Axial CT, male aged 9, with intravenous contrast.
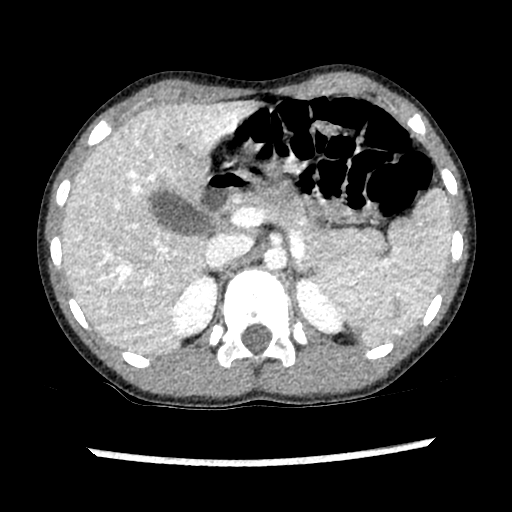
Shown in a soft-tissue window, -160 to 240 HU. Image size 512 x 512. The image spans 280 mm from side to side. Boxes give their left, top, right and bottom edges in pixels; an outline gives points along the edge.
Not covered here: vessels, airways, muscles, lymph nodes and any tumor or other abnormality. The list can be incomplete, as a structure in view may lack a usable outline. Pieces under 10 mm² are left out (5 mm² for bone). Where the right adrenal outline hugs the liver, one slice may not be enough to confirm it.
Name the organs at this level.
Spinal canal, liver, gallbladder, spleen, stomach, pancreas, duodenum, small intestine, large intestine, right kidney and left kidney.
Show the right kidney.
Outline (205, 275) (211, 276) (217, 287) (217, 298) (211, 318) (198, 332) (188, 337) (179, 337) (171, 328) (171, 311) (174, 302) (193, 280).
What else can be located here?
Spinal canal: outline (252, 323) (263, 324) (267, 326) (272, 333) (271, 340) (267, 347) (259, 355) (249, 350) (244, 345) (240, 337) (242, 330) (247, 325)
Liver: outline (233, 101) (256, 101) (258, 104) (211, 144) (205, 175) (195, 197) (166, 185) (150, 189) (146, 196) (147, 210) (163, 230) (183, 238) (205, 240) (206, 271) (183, 287) (169, 310) (169, 327) (180, 348) (170, 353) (144, 354) (108, 343) (81, 309) (68, 283) (64, 264) (64, 217) (80, 170) (107, 136) (141, 112) (177, 104)
Gallbladder: outline (160, 187) (168, 188) (179, 193) (212, 219) (215, 222) (212, 232) (205, 237) (182, 236) (162, 227) (153, 217) (148, 204) (149, 193)
Spleen: outline (437, 188) (445, 192) (452, 217) (450, 252) (441, 282) (427, 308) (410, 329) (388, 342) (366, 345) (356, 337) (339, 308) (310, 275) (325, 262) (387, 258) (391, 224) (401, 218) (410, 219) (419, 200)
Stomach: outline (247, 163) (260, 164) (270, 168) (273, 171) (272, 177) (267, 181) (260, 181) (255, 179) (248, 175) (242, 169) (243, 166)
Pancreas: outline (277, 185) (288, 186) (296, 193) (307, 220) (316, 228) (353, 228) (359, 231) (373, 228) (379, 231) (386, 243) (384, 253) (378, 256) (330, 259) (312, 269) (306, 269) (306, 241) (302, 233) (266, 221) (263, 209) (249, 205) (240, 206) (233, 211) (227, 223) (218, 218) (220, 211) (233, 196)
Duodenum: outline (226, 170) (241, 171) (251, 179) (263, 184) (263, 187) (245, 193) (232, 195) (214, 218) (197, 205) (195, 200) (210, 174)
Small intestine: outline (368, 148) (390, 153) (394, 157) (377, 165) (365, 176) (363, 193) (372, 205) (372, 214) (354, 224) (327, 227) (314, 225) (292, 184) (297, 167) (319, 159) (336, 162) (350, 160)
Large intestine: outline (319, 94) (358, 96) (379, 103) (402, 123) (411, 136) (413, 146) (429, 155) (434, 168) (433, 181) (409, 211) (384, 220) (365, 193) (368, 175) (379, 166) (394, 161) (396, 156) (392, 152) (365, 147) (346, 159) (319, 157) (309, 162) (286, 164) (262, 161) (232, 142) (232, 132) (237, 123) (261, 105)
Left kidney: outline (298, 280) (306, 280) (313, 283) (338, 310) (342, 319) (342, 324) (336, 332) (325, 333) (320, 331) (304, 317) (296, 297) (296, 283)
Skeleton: left=50, top=237, right=62, bottom=265; left=56, top=180, right=70, bottom=205; left=69, top=299, right=87, bottom=328; outline (102, 120) (107, 124) (111, 130) (103, 139) (91, 145) (88, 143) (90, 134) (92, 130); left=122, top=351, right=149, bottom=367; outline (253, 269) (275, 276) (289, 299) (287, 337) (295, 356) (291, 365) (285, 366) (278, 357) (263, 355) (272, 333) (259, 321) (248, 324) (240, 334) (241, 342) (251, 355) (233, 359) (228, 367) (221, 365) (217, 358) (218, 350) (225, 343) (223, 339) (220, 337) (215, 344) (210, 343) (210, 334) (215, 325) (222, 328) (223, 336) (228, 330) (223, 306) (229, 283) (239, 273); left=293, top=322, right=306, bottom=343; left=366, top=343, right=392, bottom=359; left=408, top=114, right=425, bottom=134; left=423, top=294, right=441, bottom=325; left=442, top=169, right=457, bottom=194; left=451, top=231, right=463, bottom=260
Outer skin contour: outline (331, 64) (366, 68) (402, 87) (434, 119) (463, 167) (473, 201) (475, 253) (465, 293) (450, 324) (394, 382) (373, 395) (346, 403) (294, 406) (256, 401) (227, 409) (184, 409) (155, 405) (111, 385) (75, 349) (63, 332) (48, 302) (38, 266) (37, 230) (42, 198) (56, 164) (74, 136) (106, 101) (151, 74) (195, 71) (236, 79) (264, 80)